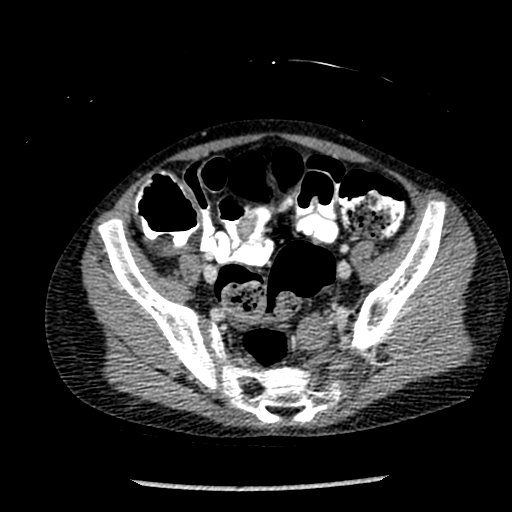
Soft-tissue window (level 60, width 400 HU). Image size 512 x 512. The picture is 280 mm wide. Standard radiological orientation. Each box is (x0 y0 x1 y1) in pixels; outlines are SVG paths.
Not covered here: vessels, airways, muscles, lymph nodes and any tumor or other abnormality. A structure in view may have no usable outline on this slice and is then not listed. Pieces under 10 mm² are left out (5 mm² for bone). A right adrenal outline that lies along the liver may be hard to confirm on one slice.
Pediatric CT, axial slice, girl aged 9.
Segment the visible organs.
Small intestine at outline M312 153L333 156L345 165L334 195L338 234L333 243L299 233L295 229L294 209L290 207L272 215L265 224L263 230L273 241L274 248L261 266L238 260L218 263L211 251L200 250L202 215L182 178L188 164L213 155L226 157L229 161L225 182L227 191L243 204L264 207L279 201L302 182L307 170V157Z. Large intestine at outline M160 169H167L177 175L195 202L200 216V223L191 235L188 248L172 256L157 255L146 247L133 214L138 190L153 172Z; outline M295 239L329 248L337 259V279L332 286L305 300L290 317L274 324L287 333L289 353L280 363L263 367L246 353L240 334L222 313L213 294V281L219 267L229 262L265 274L280 247Z; outline M279 145L291 146L302 154L305 160V171L301 180L288 193L278 196L268 204L253 203L232 194L227 183L232 159L244 150L254 149L268 161L273 149Z; (296 313 330 350); outline M354 167L373 170L391 178L405 193V212L401 223L386 239L358 236L346 230L342 224L337 190L344 174Z. The bones are at outline M112 219L121 221L134 262L150 286L168 301L189 308L197 316L202 342L213 364L216 384L213 389L196 377L172 352L173 348L151 314L118 281L98 229Z; (210 323 225 357); outline M224 366L248 370L252 373H263L282 368L297 369L308 374L303 378L307 381L304 387L311 389L318 396L312 406L316 407L324 404L327 406L325 409L316 412L308 421H296L294 417L303 411L306 406L290 405L301 399L297 393L290 390L281 395L276 394L275 397H268L273 402L281 404L264 406L269 413L279 419L275 422H263L254 413L236 406L231 401L233 397L224 391L222 377Z with a hole M241 375L256 377L267 388L266 391L260 396L249 399L244 404L240 399L239 392L241 390L236 380Z; outline M431 202H442L444 214L438 249L430 268L394 318L389 328L391 331H387L380 341L364 349L353 346L354 325L365 299L393 274L405 258Z. Skin surface: outline M248 119L302 120L335 128L442 180L463 196L484 220L510 267V298L485 368L462 401L429 415L356 433L311 438L214 439L153 429L117 419L87 405L67 387L48 348L45 306L52 272L74 233L120 181L160 150L204 128Z.